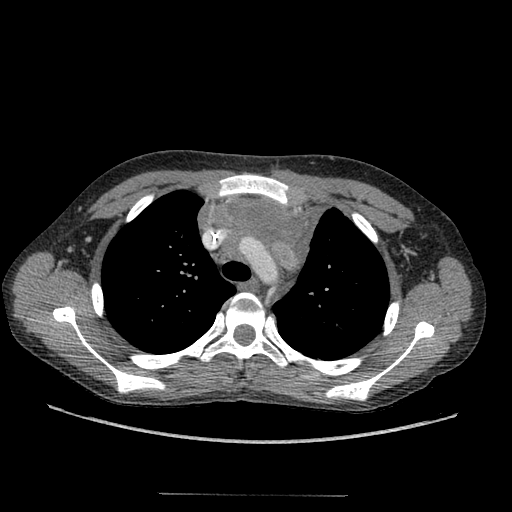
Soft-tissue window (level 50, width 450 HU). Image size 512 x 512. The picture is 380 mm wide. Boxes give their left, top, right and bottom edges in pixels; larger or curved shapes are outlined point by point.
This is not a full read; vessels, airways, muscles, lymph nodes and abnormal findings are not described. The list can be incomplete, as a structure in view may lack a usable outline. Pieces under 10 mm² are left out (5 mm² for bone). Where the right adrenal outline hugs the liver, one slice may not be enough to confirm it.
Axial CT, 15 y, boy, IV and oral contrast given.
Outlined structures:
Vertebral canal at left=233, top=324, right=255, bottom=345. Right lung at outline (178, 190) (190, 192) (202, 200) (195, 216) (201, 245) (214, 264) (215, 279) (221, 284) (231, 285) (235, 291) (221, 304) (209, 328) (194, 341) (176, 351) (154, 353) (131, 343) (108, 318) (102, 288) (102, 264) (110, 243) (125, 226) (153, 202) with a hole (181, 269) (198, 278) (182, 276) (179, 273). Left lung: outline (333, 208) (377, 251) (387, 274) (389, 298) (381, 326) (373, 337) (348, 355) (323, 359) (295, 349) (284, 339) (278, 330) (274, 305) (297, 283) (310, 252) (314, 231) (325, 212). Esophagus at left=237, top=278, right=257, bottom=292. Bone: outline (67, 306) (73, 309) (77, 328) (85, 341) (106, 362) (117, 370) (125, 373) (156, 379) (163, 384) (163, 388) (160, 389) (153, 387) (144, 387) (127, 391) (120, 391) (118, 389) (115, 374) (82, 343) (74, 327) (69, 322) (59, 322) (54, 318) (53, 311) (56, 308); left=91, top=283, right=102, bottom=315; outline (145, 196) (152, 196) (151, 201) (132, 219) (128, 221) (126, 219) (130, 210) (139, 200); outline (231, 307) (246, 312) (261, 309) (265, 319) (270, 317) (273, 320) (277, 333) (284, 342) (306, 358) (326, 362) (350, 358) (357, 358) (360, 361) (346, 373) (331, 375) (315, 368) (306, 359) (286, 358) (286, 364) (281, 366) (262, 353) (239, 358) (233, 353) (221, 351) (206, 361) (195, 355) (184, 354) (175, 363) (152, 369) (140, 367) (132, 360) (134, 355) (166, 355) (184, 350) (211, 328) (217, 315) (221, 313) (224, 318) with a hole (241, 323) (249, 324) (255, 330) (255, 339) (247, 346) (238, 344) (233, 338) (234, 328) with a hole (224, 325) (228, 329) (227, 332) (202, 354) (203, 346) (217, 335) with a hole (264, 327) (268, 336) (285, 353) (285, 358) (262, 335); left=217, top=175, right=287, bottom=203; outline (242, 292) (250, 293) (255, 296) (260, 303) (261, 307) (253, 300) (248, 298) (240, 298) (231, 304) (233, 298); outline (421, 321) (424, 321) (433, 326) (433, 334) (427, 338) (420, 338) (398, 363) (380, 376) (371, 385) (368, 389) (365, 398) (336, 398) (334, 396) (329, 397) (326, 394) (329, 390) (336, 386) (368, 380) (389, 367) (408, 348) (414, 338) (415, 327); outline (353, 214) (359, 214) (369, 223) (377, 236) (376, 241) (373, 241) (356, 224) (352, 216); left=384, top=303, right=398, bottom=335. Body surface (skin): outline (166, 150) (257, 156) (339, 156) (369, 164) (401, 180) (454, 224) (481, 277) (485, 316) (474, 348) (459, 365) (423, 388) (391, 405) (361, 413) (247, 401) (180, 407) (122, 405) (94, 395) (55, 371) (16, 339) (1, 292) (4, 276) (18, 255) (98, 177) (137, 156).